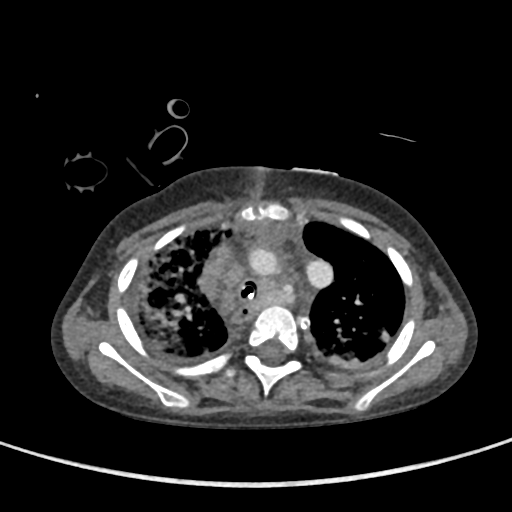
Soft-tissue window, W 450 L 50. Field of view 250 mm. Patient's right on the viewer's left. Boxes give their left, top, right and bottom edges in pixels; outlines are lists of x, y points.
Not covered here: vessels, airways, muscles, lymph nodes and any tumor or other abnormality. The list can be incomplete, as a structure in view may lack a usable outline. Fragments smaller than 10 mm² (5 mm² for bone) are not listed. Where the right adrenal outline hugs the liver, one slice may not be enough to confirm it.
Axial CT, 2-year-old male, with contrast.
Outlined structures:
- Spinal canal: left=260, top=341, right=284, bottom=364
- Right lung: outline (202, 230) (213, 231) (215, 234) (220, 233) (219, 240) (210, 250) (203, 261) (200, 272) (193, 280) (189, 281) (185, 276) (185, 269) (172, 260) (172, 253) (181, 248) (185, 241) (188, 238) (192, 237) (197, 231); left=177, top=301, right=227, bottom=355; 7.7 cm²
- Left lung: outline (311, 222) (323, 222) (365, 240) (387, 257) (401, 281) (404, 296) (401, 321) (393, 333) (384, 329) (378, 337) (381, 348) (362, 359) (352, 351) (336, 352) (320, 347) (312, 333) (310, 312) (313, 302) (319, 292) (334, 280) (334, 269) (304, 243) (304, 228); 22.0 cm²
- Thymus: left=252, top=221, right=286, bottom=250; 2.0 cm²
- Esophagus: left=231, top=305, right=257, bottom=324
- Bones: outline (102, 342) (108, 343) (128, 365) (145, 378) (163, 388) (182, 396) (187, 401) (187, 404) (184, 406) (166, 405) (162, 401) (158, 393) (151, 386) (131, 372) (117, 360) (103, 354) (99, 349) (99, 345); outline (120, 308) (126, 313) (132, 323) (133, 328) (139, 338) (141, 347) (145, 353) (144, 355) (135, 349) (125, 338) (117, 319) (117, 311); left=118, top=259, right=137, bottom=291; left=155, top=227, right=183, bottom=249; outline (220, 356) (226, 357) (224, 363) (219, 368) (212, 371) (196, 375) (185, 375) (177, 371) (183, 368) (192, 368) (198, 366); outline (247, 356) (255, 356) (262, 365) (270, 368) (284, 366) (290, 361) (296, 361) (299, 363) (300, 366) (294, 371) (287, 373) (277, 379) (269, 387) (267, 393) (265, 393) (262, 381) (246, 363) (245, 359); left=250, top=306, right=297, bottom=350; left=341, top=219, right=369, bottom=237; outline (427, 341) (432, 341) (434, 343) (433, 351) (429, 355) (413, 363) (393, 381) (382, 388) (366, 405) (366, 402) (364, 400) (361, 403) (360, 408) (356, 406) (360, 399) (369, 391) (389, 379) (403, 368); left=388, top=248, right=411, bottom=284; outline (410, 321) (413, 322) (413, 331) (409, 343) (403, 353) (394, 362) (389, 363) (388, 353) (404, 326)
- Skin surface: outline (222, 166) (268, 166) (305, 174) (332, 172) (374, 188) (402, 206) (434, 242) (473, 312) (477, 340) (471, 360) (461, 376) (432, 401) (408, 411) (352, 423) (291, 429) (208, 429) (152, 423) (115, 413) (87, 399) (66, 378) (52, 350) (52, 323) (56, 311) (86, 255) (108, 223) (131, 204) (182, 176)